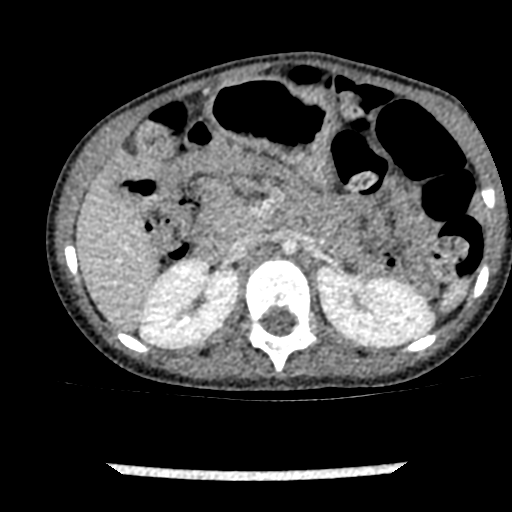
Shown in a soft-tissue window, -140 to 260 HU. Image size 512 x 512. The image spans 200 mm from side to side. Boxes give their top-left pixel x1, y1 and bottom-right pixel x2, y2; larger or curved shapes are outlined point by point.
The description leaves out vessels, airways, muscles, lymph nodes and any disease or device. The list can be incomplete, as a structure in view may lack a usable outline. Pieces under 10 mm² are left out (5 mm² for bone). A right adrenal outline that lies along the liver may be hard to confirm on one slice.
Pediatric CT, axial slice, female, 4 years old, IV contrast given.
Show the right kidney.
Outline [187, 259, 201, 260, 209, 272, 231, 269, 236, 275, 235, 299, 223, 322, 201, 341, 184, 347, 153, 345, 141, 336, 139, 330, 145, 300, 168, 269].
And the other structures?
Spinal canal: x1=263 y1=307 x2=295 y2=334
Liver: outline [98, 176, 138, 225, 155, 262, 153, 280, 132, 331, 117, 327, 96, 304, 86, 285, 78, 257, 79, 214, 84, 198]
Spleen: x1=439 y1=281 x2=469 y2=313
Stomach: outline [254, 76, 275, 77, 313, 90, 333, 107, 336, 120, 328, 145, 334, 177, 331, 188, 310, 185, 287, 162, 230, 139, 213, 123, 207, 110, 210, 94, 226, 83]
Pancreas: x1=211 y1=203 x2=269 y2=235
Duodenum: x1=191 y1=235 x2=233 y2=261; x1=267 y1=211 x2=299 y2=228
Small intestine: outline [218, 134, 236, 148, 279, 162, 308, 187, 321, 192, 366, 199, 377, 194, 391, 175, 404, 180, 413, 190, 422, 214, 433, 226, 423, 265, 428, 278, 439, 287, 436, 295, 428, 299, 414, 287, 390, 275, 360, 275, 303, 231, 300, 228, 302, 218, 296, 212, 281, 208, 274, 197, 262, 191, 249, 193, 243, 201, 231, 202, 216, 217, 209, 231, 196, 238, 206, 202, 204, 187, 198, 180, 180, 179, 164, 189, 161, 179, 155, 175, 127, 174, 120, 177, 116, 181, 117, 191, 124, 201, 135, 205, 134, 217, 102, 174, 105, 164, 118, 148, 146, 166, 161, 168, 194, 152, 212, 148]; x1=474 y1=194 x2=482 y2=218
Large intestine: outline [128, 176, 158, 178, 162, 192, 185, 180, 196, 182, 201, 187, 204, 195, 203, 207, 189, 250, 179, 261, 161, 265, 157, 260, 140, 226, 138, 203, 126, 200, 118, 188, 118, 182]; outline [174, 98, 184, 98, 190, 102, 193, 111, 212, 126, 215, 140, 206, 149, 190, 151, 166, 165, 153, 166, 144, 162, 137, 154, 131, 142, 131, 136, 139, 121, 151, 109]; outline [297, 64, 370, 82, 411, 98, 433, 113, 454, 135, 465, 152, 476, 181, 471, 209, 482, 224, 485, 240, 482, 264, 470, 278, 444, 283, 428, 274, 426, 254, 436, 228, 424, 214, 413, 187, 394, 167, 390, 168, 382, 187, 367, 197, 352, 195, 339, 186, 331, 164, 330, 147, 340, 124, 340, 112, 321, 92, 297, 84, 288, 77, 290, 67]
Left kidney: outline [321, 267, 353, 275, 363, 282, 386, 277, 409, 286, 431, 308, 435, 317, 432, 328, 415, 339, 392, 346, 371, 346, 348, 339, 331, 324, 322, 309, 317, 279, 317, 271]
Skeleton: x1=65 y1=246 x2=77 y2=273; x1=118 y1=333 x2=147 y2=352; outline [277, 259, 291, 262, 307, 282, 310, 314, 308, 324, 315, 337, 306, 347, 290, 352, 279, 371, 270, 356, 261, 348, 255, 347, 249, 338, 254, 322, 246, 299, 246, 285, 253, 271, 264, 262] with a hole [274, 304, 286, 305, 297, 316, 299, 323, 286, 336, 274, 336, 256, 321]; x1=407 y1=335 x2=435 y2=351; x1=474 y1=266 x2=488 y2=297; x1=482 y1=188 x2=494 y2=207
Outer skin contour: outline [272, 54, 332, 56, 441, 90, 461, 106, 487, 150, 510, 203, 507, 208, 511, 239, 511, 270, 507, 280, 510, 280, 510, 285, 468, 341, 443, 363, 419, 377, 375, 388, 301, 392, 226, 392, 159, 383, 127, 371, 98, 350, 74, 323, 56, 291, 46, 254, 48, 209, 58, 176, 83, 136, 115, 109, 183, 76, 237, 60]